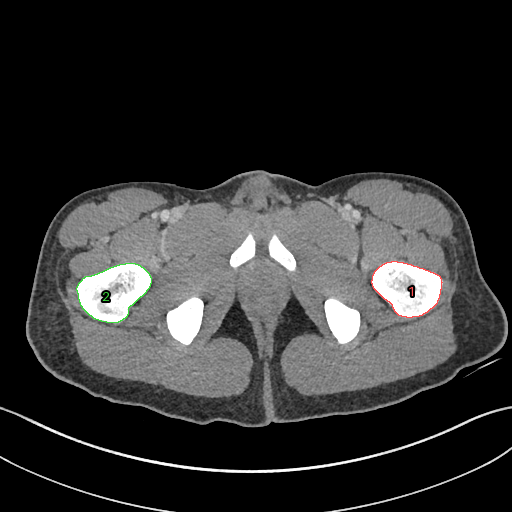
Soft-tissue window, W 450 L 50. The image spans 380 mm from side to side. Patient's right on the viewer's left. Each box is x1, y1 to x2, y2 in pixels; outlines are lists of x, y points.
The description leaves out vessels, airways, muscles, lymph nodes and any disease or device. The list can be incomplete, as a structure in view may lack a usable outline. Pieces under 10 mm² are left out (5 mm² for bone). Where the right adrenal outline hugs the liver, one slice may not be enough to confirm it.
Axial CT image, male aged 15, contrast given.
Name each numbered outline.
1: left proximal femur
2: right proximal femur
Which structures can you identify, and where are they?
Right proximal femur at outline [125, 263, 138, 264, 149, 273, 151, 277, 149, 288, 128, 308, 128, 314, 122, 320, 106, 322, 93, 318, 80, 305, 76, 290, 78, 283, 85, 276]. Left proximal femur at outline [391, 261, 411, 264, 440, 276, 442, 282, 439, 298, 437, 303, 427, 312, 412, 317, 398, 315, 392, 305, 373, 288, 371, 280, 374, 271, 382, 264]. Other bones: outline [192, 297, 199, 298, 203, 303, 202, 319, 198, 332, 192, 340, 188, 344, 183, 344, 174, 338, 170, 333, 167, 326, 166, 316, 169, 311, 176, 308]; outline [249, 234, 251, 234, 255, 243, 254, 254, 251, 258, 234, 267, 230, 264, 230, 257, 243, 243]; outline [274, 235, 293, 256, 295, 260, 294, 269, 289, 270, 270, 255, 269, 243]; outline [330, 298, 336, 299, 349, 308, 356, 310, 360, 316, 360, 325, 356, 335, 351, 340, 343, 344, 340, 343, 332, 333, 326, 319, 324, 303, 326, 300]. Skin surface: outline [256, 170, 314, 185, 366, 172, 403, 174, 431, 182, 445, 191, 467, 221, 481, 274, 509, 323, 509, 332, 497, 354, 441, 385, 386, 407, 354, 415, 318, 417, 259, 427, 242, 427, 225, 421, 191, 423, 145, 407, 108, 401, 59, 379, 41, 364, 26, 334, 28, 306, 46, 232, 65, 204, 84, 192, 114, 184, 162, 182, 200, 190].